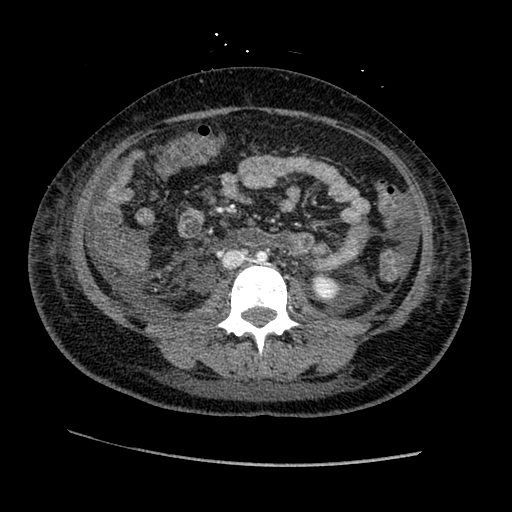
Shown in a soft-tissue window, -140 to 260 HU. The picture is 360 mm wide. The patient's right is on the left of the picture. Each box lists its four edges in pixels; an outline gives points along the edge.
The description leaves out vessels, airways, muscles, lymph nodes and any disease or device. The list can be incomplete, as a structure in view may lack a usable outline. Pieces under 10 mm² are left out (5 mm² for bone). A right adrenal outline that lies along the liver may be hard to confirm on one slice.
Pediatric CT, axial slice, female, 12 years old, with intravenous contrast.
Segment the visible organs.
Large intestine: outline (112, 226) (131, 227) (139, 232) (149, 250) (149, 261) (144, 269) (135, 271) (117, 270) (108, 263) (90, 254) (89, 245) (93, 237) (98, 232); outline (205, 122) (217, 124) (223, 128) (226, 134) (223, 147) (208, 161) (185, 167) (164, 181) (160, 180) (152, 165) (156, 158) (150, 155) (150, 150) (155, 146) (166, 144) (177, 135); outline (379, 178) (388, 180) (400, 190) (409, 188) (417, 211) (417, 218) (413, 223) (408, 225) (396, 225) (389, 228) (385, 228) (383, 226) (377, 206) (378, 195) (374, 188) (374, 182); outline (387, 249) (392, 250) (395, 256) (399, 276) (398, 279) (395, 281) (384, 280) (379, 272) (378, 262) (380, 254); 33.7 cm²
Small intestine: outline (134, 147) (137, 147) (141, 151) (141, 156) (134, 163) (126, 183) (126, 186) (132, 189) (134, 193) (129, 200) (121, 202) (118, 205) (121, 214) (121, 218) (118, 221) (101, 221) (93, 214) (91, 208) (92, 201) (100, 182) (108, 168); outline (139, 207) (150, 207) (155, 211) (155, 221) (153, 224) (148, 226) (142, 226) (138, 223) (135, 215); outline (189, 208) (196, 208) (203, 212) (204, 224) (199, 233) (190, 238) (185, 238) (178, 233) (177, 228) (182, 213); outline (258, 155) (306, 156) (329, 163) (370, 202) (367, 218) (371, 230) (362, 252) (354, 261) (323, 271) (284, 249) (270, 245) (248, 247) (234, 239) (233, 233) (247, 226) (259, 227) (269, 234) (305, 231) (317, 243) (332, 245) (345, 234) (345, 226) (339, 219) (342, 207) (331, 198) (326, 186) (309, 174) (295, 207) (288, 213) (281, 210) (280, 204) (291, 175) (272, 187) (250, 189) (252, 200) (246, 205) (225, 197) (221, 191) (220, 176) (223, 173) (233, 174) (241, 161); 56.0 cm²
Left kidney: outline (318, 276) (327, 276) (335, 282) (337, 288) (332, 298) (327, 300) (323, 299) (316, 293) (314, 288) (314, 279); 2.3 cm²
Bones: outline (260, 265) (274, 269) (281, 276) (288, 296) (285, 310) (287, 316) (296, 323) (280, 334) (273, 331) (268, 332) (264, 336) (261, 351) (251, 332) (246, 331) (238, 336) (219, 325) (230, 313) (230, 294) (238, 275) (250, 266) with a hole (257, 303) (264, 304) (275, 314) (275, 318) (270, 324) (260, 328) (247, 325) (241, 319) (242, 311)
Skin surface: outline (232, 66) (291, 70) (329, 82) (358, 97) (419, 147) (441, 174) (457, 202) (471, 253) (471, 283) (463, 317) (451, 343) (434, 367) (413, 386) (386, 401) (330, 417) (214, 417) (163, 409) (116, 391) (84, 374) (62, 354) (40, 319) (28, 277) (28, 244) (42, 197) (57, 172) (100, 127) (143, 95) (188, 74)